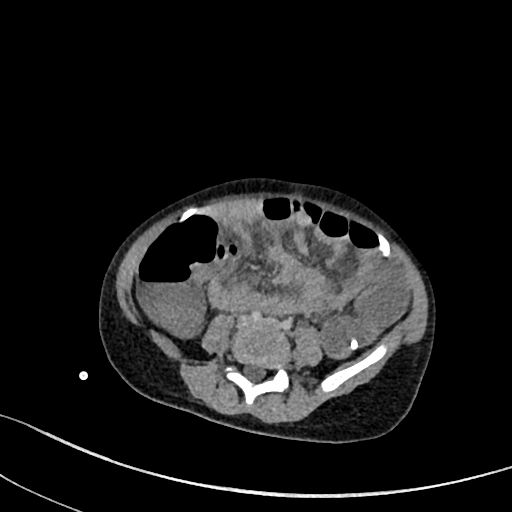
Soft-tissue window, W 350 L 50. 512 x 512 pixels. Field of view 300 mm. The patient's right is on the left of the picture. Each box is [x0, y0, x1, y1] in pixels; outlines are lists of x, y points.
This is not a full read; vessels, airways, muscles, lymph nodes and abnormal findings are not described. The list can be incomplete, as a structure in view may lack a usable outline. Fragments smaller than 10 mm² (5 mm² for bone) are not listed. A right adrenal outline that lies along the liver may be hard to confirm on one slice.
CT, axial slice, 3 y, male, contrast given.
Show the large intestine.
Outline 197,212 208,214 218,222 217,241 225,247 225,257 202,285 206,301 204,328 196,338 184,340 159,328 144,313 138,304 135,278 140,257 152,239 171,222; [261, 196, 292, 220]; outline 390,256 398,258 407,273 410,300 404,314 369,346 345,359 329,357 321,344 322,324 332,314 345,311.
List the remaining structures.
Small intestine: outline 251,197 260,198 262,217 272,222 282,222 292,216 293,198 311,201 347,216 377,234 383,260 371,279 346,305 322,316 311,312 272,314 259,310 212,309 206,292 207,284 223,265 227,248 219,240 220,222 201,208 215,202
Bones: outline 280,371 283,371 287,377 286,387 281,391 266,391 260,393 249,403 246,400 244,391 228,377 229,373 235,372 245,378 253,386 256,386 270,381; outline 379,347 383,347 385,350 379,359 350,376 334,389 327,391 323,388 322,383 327,378 341,370 360,362
Skin surface: outline 254,176 328,186 355,197 399,232 429,277 435,302 435,328 429,360 408,412 392,429 378,437 328,444 271,437 228,427 145,397 119,375 106,355 98,323 99,298 106,270 122,242 143,221 172,202 213,184